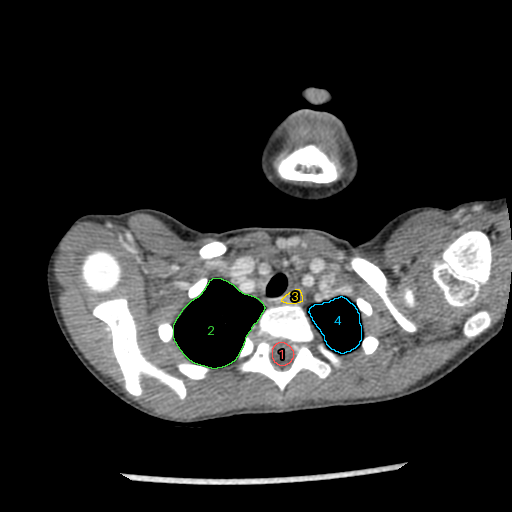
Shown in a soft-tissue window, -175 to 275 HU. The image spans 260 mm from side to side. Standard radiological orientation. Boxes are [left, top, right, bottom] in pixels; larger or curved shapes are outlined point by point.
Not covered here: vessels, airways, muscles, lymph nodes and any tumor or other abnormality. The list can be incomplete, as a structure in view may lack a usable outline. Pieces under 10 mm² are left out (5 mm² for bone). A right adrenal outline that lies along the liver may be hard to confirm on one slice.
Axial CT, 7 y, female, IV and oral contrast given.
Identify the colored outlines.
1: spinal canal
2: right lung
3: esophagus
4: left lung
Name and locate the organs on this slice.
Right lung: outline 212,278 228,281 243,293 258,298 265,307 246,336 236,359 217,368 189,360 173,338 176,318. Spinal canal at [272, 342, 294, 365]. Esophagus: [281, 289, 302, 303]. The left lung is at [308, 296, 361, 353]. Bones at [83, 252, 119, 291]; outline 120,298 127,302 127,308 135,324 136,342 141,355 157,369 182,381 186,390 183,398 166,383 146,373 139,375 141,388 139,395 134,395 127,390 120,365 113,352 111,331 106,329 108,325 103,320 93,314 94,309 99,304; [158, 323, 172, 342]; [179, 363, 207, 379]; [188, 278, 207, 297]; [199, 241, 225, 258]; [240, 338, 253, 356]; outline 262,342 269,345 269,361 278,371 288,370 292,366 298,350 302,347 306,347 314,358 328,365 330,371 325,377 321,378 313,371 302,368 281,389 271,378 266,375 260,372 244,371 241,368 254,355 258,345; [260, 305, 312, 341]; [278, 145, 337, 183]; [320, 347, 338, 364]; outline 355,258 364,259 376,266 381,271 386,279 385,293 388,299 393,306 408,321 414,325 415,329 413,331 408,331 400,325 385,304 383,299 352,267 351,263; [356, 298, 372, 315]; [362, 336, 378, 354]; [405, 290, 413, 305]; outline 470,231 481,232 489,242 491,252 489,275 484,283 478,283 477,294 471,302 465,307 459,307 452,305 446,299 444,291 433,277 433,271 435,264 442,264 445,261 444,252 458,238; [464, 312, 490, 336]. Skin surface: outline 480,200 499,202 510,211 510,302 501,324 483,346 448,374 397,399 198,422 159,419 123,401 87,369 64,336 50,300 48,265 52,253 68,229 86,216 153,210 203,231 250,227 307,228 357,242 369,238 392,219 410,210 447,208; outline 312,98 318,98 345,128 355,150 356,169 350,182 340,191 327,197 305,199 277,188 264,172 262,157 275,129.